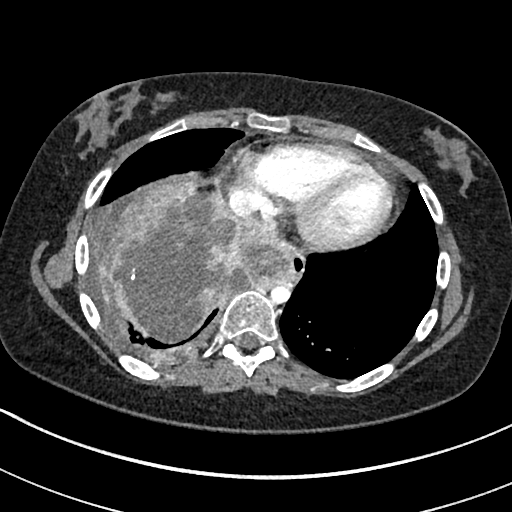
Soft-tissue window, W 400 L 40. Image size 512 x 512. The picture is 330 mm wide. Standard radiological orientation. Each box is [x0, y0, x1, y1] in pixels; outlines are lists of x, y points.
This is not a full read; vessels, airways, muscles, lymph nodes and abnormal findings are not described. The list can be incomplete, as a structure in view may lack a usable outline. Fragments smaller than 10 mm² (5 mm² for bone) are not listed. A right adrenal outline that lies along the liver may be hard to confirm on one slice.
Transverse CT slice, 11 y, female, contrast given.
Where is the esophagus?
At [290, 254, 303, 273].
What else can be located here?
- Spinal canal: [240, 333, 258, 349]
- Right lung: outline 210,128 229,128 242,134 225,147 216,161 207,167 169,173 141,183 106,203 102,202 106,187 115,172 141,148 179,132
- Left lung: outline 413,186 429,212 437,238 435,289 429,308 408,342 385,363 351,378 332,377 317,371 290,350 279,324 284,308 306,270 307,259 313,254 351,252 385,234 404,209
- Heart: outline 278,137 324,140 351,146 387,165 401,185 401,204 388,228 373,239 352,247 306,250 292,243 261,207 234,198 221,189 222,169 235,150 251,142
- Right breast: outline 148,79 169,79 200,86 207,90 208,102 201,109 123,143 81,181 70,185 58,181 48,170 46,154 65,121 95,96 123,84
- Left breast: outline 426,121 443,122 458,129 480,150 494,170 501,187 501,203 494,222 485,231 468,229 451,216 437,184 404,146 406,129
- Skeleton: [75, 236, 88, 273]; outline 81,294 85,294 89,297 99,315 99,321 94,328 88,322 82,310 80,303; outline 107,169 110,171 110,175 107,181 95,201 91,205 86,207 85,198 89,185 100,172; outline 122,356 130,356 147,364 158,374 158,376 154,379 144,379 130,373 120,362 120,358; outline 181,120 183,120 184,122 184,129 175,131 162,137 158,137 151,140 150,139 155,133; [204, 336, 222, 356]; [221, 291, 277, 340]; outline 229,343 233,345 241,356 254,356 259,352 261,348 265,346 271,346 274,355 273,357 260,362 254,368 251,375 249,376 238,364 235,364 232,359 226,357 222,353 224,346; [247, 112, 289, 131]; [279, 346, 287, 357]; outline 387,364 391,365 391,372 382,380 373,385 358,391 341,391 337,388 338,386 348,384 358,377; [354, 134, 379, 151]; outline 432,309 434,309 437,312 436,320 427,335 421,340 419,340 416,336 416,330 425,315; outline 422,184 427,186 433,192 440,205 442,211 442,220 440,223 435,221 432,217 430,210 420,192 419,186; [436, 252, 450, 287]
- Outer skin contour: outline 185,72 258,72 373,90 441,116 481,149 497,173 510,202 511,302 489,360 479,376 459,396 421,413 353,429 289,435 206,431 135,417 74,395 28,373 1,347 1,225 50,132 77,106 102,90 133,80